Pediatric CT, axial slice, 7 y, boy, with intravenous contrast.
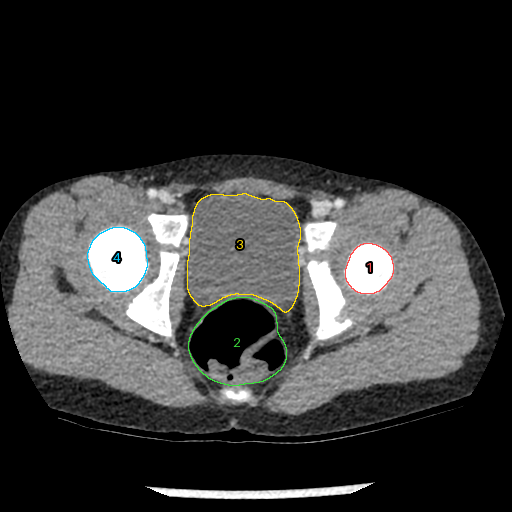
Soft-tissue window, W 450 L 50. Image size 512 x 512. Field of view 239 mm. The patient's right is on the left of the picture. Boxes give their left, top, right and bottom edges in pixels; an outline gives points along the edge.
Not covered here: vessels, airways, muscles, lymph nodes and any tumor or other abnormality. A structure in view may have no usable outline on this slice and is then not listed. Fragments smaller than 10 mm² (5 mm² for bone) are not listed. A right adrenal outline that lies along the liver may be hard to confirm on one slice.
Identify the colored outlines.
1: left femoral head
2: rectum
3: urinary bladder
4: right femoral head
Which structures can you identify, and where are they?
[{"structure": "urinary bladder", "location": ["outline (242, 193) (284, 201) (297, 217) (300, 227) (297, 247) (299, 285) (295, 301) (286, 312) (252, 294) (231, 294) (201, 306) (188, 292) (189, 238) (197, 202) (210, 194)"]},
{"structure": "rectum", "location": ["outline (235, 297) (253, 298) (275, 312) (277, 331) (286, 347) (286, 359) (280, 370) (263, 381) (239, 385) (214, 381) (198, 369) (190, 356) (188, 341) (196, 324) (212, 308)"]},
{"structure": "right femoral head", "location": ["outline (112, 227) (124, 227) (135, 232) (145, 245) (147, 258) (145, 273) (135, 287) (126, 291) (110, 291) (92, 274) (88, 264) (87, 252) (92, 240) (99, 233)"]},
{"structure": "left femoral head", "location": ["outline (363, 243) (372, 243) (382, 247) (391, 256) (393, 263) (391, 278) (379, 291) (374, 293) (360, 293) (355, 291) (351, 288) (345, 278) (345, 268) (350, 254) (357, 246)"]},
{"structure": "other bones", "location": ["outline (162, 252) (172, 252) (178, 256) (169, 294) (168, 313) (171, 333) (167, 336) (143, 326) (129, 317) (126, 312) (134, 298) (157, 278) (160, 272) (160, 255)", "outline (152, 214) (161, 214) (168, 216) (182, 215) (186, 218) (187, 224) (185, 231) (180, 242) (177, 245) (170, 243) (162, 243) (156, 238) (148, 219)", "left=226, top=390, right=247, bottom=399", "outline (321, 222) (332, 222) (335, 225) (335, 228) (325, 248) (317, 248) (310, 250) (308, 248) (306, 240) (305, 228) (309, 224)", "outline (311, 261) (325, 262) (327, 264) (344, 299) (344, 304) (339, 312) (338, 319) (341, 322) (347, 319) (350, 321) (350, 324) (346, 328) (335, 335) (324, 339) (319, 338) (317, 335) (320, 321) (320, 310) (314, 286) (308, 272) (308, 264)"]},
{"structure": "skin surface", "location": ["outline (212, 154) (289, 158) (389, 182) (428, 198) (457, 216) (479, 246) (501, 303) (499, 331) (473, 387) (459, 399) (424, 411) (355, 429) (303, 437) (272, 437) (239, 431) (208, 435) (142, 431) (85, 419) (54, 407) (32, 378) (1, 302) (1, 229) (30, 197) (57, 182) (98, 172)"]}]